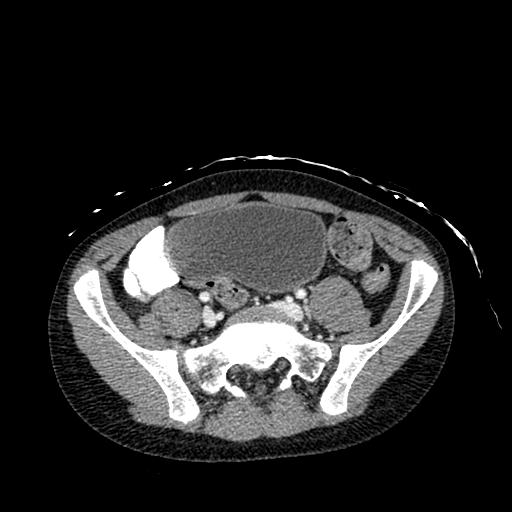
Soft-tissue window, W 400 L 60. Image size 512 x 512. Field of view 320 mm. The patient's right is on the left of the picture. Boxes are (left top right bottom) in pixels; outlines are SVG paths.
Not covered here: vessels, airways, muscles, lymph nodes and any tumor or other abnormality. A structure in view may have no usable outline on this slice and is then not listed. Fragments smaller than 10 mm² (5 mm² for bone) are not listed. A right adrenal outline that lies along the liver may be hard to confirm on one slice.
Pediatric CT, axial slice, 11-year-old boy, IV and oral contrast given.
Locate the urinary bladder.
Outline M250 202L310 212L319 217L325 234V258L312 280L290 289L267 291L229 276L187 277L170 267L166 243L175 224Z; 43.7 cm².
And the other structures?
Large intestine: outline M126 269L130 270L137 280L138 293L136 295H131L123 284V272Z; outline M214 278H224L245 289L247 291V299L243 306L237 309L226 308L218 301L211 291L205 288L191 287L185 285L182 282L184 279L208 281Z; outline M341 214L356 217L367 227L371 234V260L369 266L362 271H351L340 265L334 259L330 251L327 242L328 225L335 217Z; outline M382 263H386L389 267V281L381 291L374 294H369L364 290L362 286V279L366 272Z; 16.3 cm²
Small intestine: outline M157 226L163 227L161 252L167 267L179 279L175 283L164 287L156 293L150 294L144 290L140 278L130 268L129 257L135 245Z; 7.6 cm²
Bones: outline M93 269L98 273L106 311L123 335L142 348L176 351L178 373L199 410L195 418L184 423L170 417L167 396L154 377L84 310L74 292V285L81 276Z; outline M274 321L285 323L305 338L329 347L331 356L315 379H304L295 373L289 378L290 385L281 389L280 384L287 378L292 366L282 355L266 368L235 363L226 370V381L239 388L245 396L234 395L223 385L214 392L197 385L185 363L186 350L211 343L237 323Z; outline M414 260H422L437 273V279L429 295L401 327L367 359L349 388L345 411L334 415L325 412L320 401L338 367L342 346L372 342L393 325L402 312L407 298L411 263Z
Skin surface: outline M263 164L302 168L337 180L408 216L439 242L449 262L455 298L453 338L441 372L419 404L394 427L369 441L330 453L238 463H196L145 455L111 441L94 430L70 405L58 384L50 358L48 317L66 260L76 246L97 229L165 190L210 172Z